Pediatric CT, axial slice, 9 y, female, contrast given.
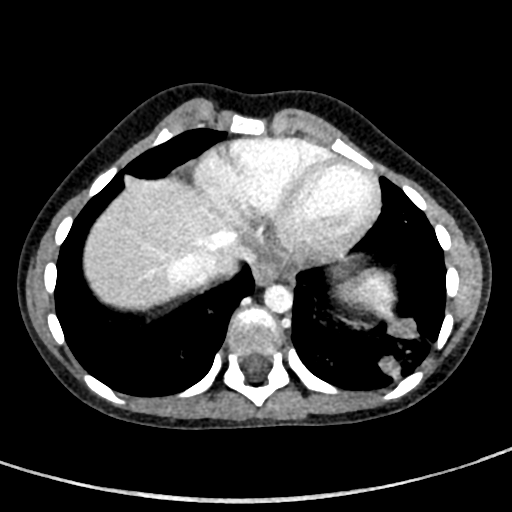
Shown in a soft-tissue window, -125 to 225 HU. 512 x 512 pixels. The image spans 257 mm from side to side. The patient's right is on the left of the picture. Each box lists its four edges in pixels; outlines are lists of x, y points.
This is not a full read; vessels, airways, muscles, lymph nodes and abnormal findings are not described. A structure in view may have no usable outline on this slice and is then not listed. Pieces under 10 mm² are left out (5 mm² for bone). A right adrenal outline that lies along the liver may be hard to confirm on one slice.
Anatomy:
Spinal canal: outline (250, 353) (262, 353) (266, 355) (271, 362) (271, 367) (266, 378) (260, 382) (252, 382) (247, 380) (239, 368) (239, 364) (242, 357). Right lung at outline (118, 175) (121, 188) (85, 228) (73, 264) (79, 295) (77, 300) (94, 318) (124, 336) (136, 334) (143, 341) (144, 336) (147, 339) (165, 332) (185, 314) (185, 309) (194, 308) (198, 302) (205, 306) (203, 318) (210, 319) (216, 314) (209, 304) (212, 295) (218, 298) (243, 279) (252, 285) (231, 310) (223, 340) (213, 354) (207, 372) (188, 387) (171, 393) (137, 395) (101, 381) (80, 362) (58, 318) (56, 283) (62, 245) (88, 203); outline (193, 130) (212, 130) (220, 133) (221, 136) (206, 147) (200, 149) (194, 155) (177, 163) (162, 175) (154, 177) (144, 175) (139, 177) (125, 170) (131, 162) (149, 150) (153, 150) (173, 138). Left lung at outline (299, 291) (307, 300) (309, 319) (312, 324) (329, 334) (343, 336) (348, 341) (352, 337) (357, 337) (374, 340) (379, 345) (379, 350) (373, 353) (377, 368) (373, 386) (345, 387) (340, 384) (342, 381) (340, 379) (330, 374) (323, 379) (308, 368) (294, 343) (292, 326) (294, 301) with a hole (326, 341) (329, 341) (332, 346) (332, 356) (336, 364) (330, 368) (321, 360) (314, 367) (311, 363) (313, 355) (308, 351) (310, 347) (308, 344) (316, 347); outline (383, 179) (398, 188) (423, 214) (441, 249) (445, 269) (443, 317) (437, 336) (432, 339) (420, 332) (419, 321) (414, 315) (420, 277) (410, 253) (392, 237) (388, 239) (378, 235) (374, 239) (370, 238) (372, 230) (380, 225) (378, 220) (385, 205) (382, 195). The heart is at outline (252, 136) (283, 136) (311, 142) (375, 174) (380, 208) (365, 233) (341, 255) (318, 265) (294, 263) (243, 236) (196, 189) (193, 168) (196, 160) (211, 147) (227, 140). The esophagus is at outline (264, 260) (274, 261) (279, 268) (279, 274) (272, 282) (266, 285) (258, 285) (252, 273) (252, 265). Liver at outline (164, 179) (181, 182) (193, 189) (233, 226) (240, 236) (237, 265) (226, 275) (147, 309) (127, 310) (104, 303) (94, 295) (84, 267) (84, 251) (92, 228) (129, 186). Spleen: outline (369, 268) (382, 268) (394, 277) (396, 284) (396, 296) (394, 300) (382, 306) (369, 308) (355, 308) (343, 302) (336, 294) (334, 287) (349, 277). The stomach is at outline (356, 257) (364, 259) (367, 262) (367, 265) (336, 284) (330, 285) (324, 276) (324, 269) (327, 266) (336, 262). Bones: left=44, top=264, right=55, bottom=291; left=48, top=315, right=63, bottom=342; left=56, top=218, right=71, bottom=243; left=85, top=376, right=119, bottom=402; left=90, top=169, right=115, bottom=194; left=156, top=130, right=170, bottom=143; outline (216, 357) (219, 358) (220, 365) (211, 383) (205, 389) (198, 393) (193, 395) (185, 395) (184, 393) (189, 388) (199, 382) (209, 372); outline (276, 354) (279, 354) (281, 356) (281, 362) (287, 375) (287, 382) (274, 390) (259, 405) (254, 403) (244, 394) (226, 383) (224, 377) (230, 364) (230, 357) (234, 356) (243, 376) (243, 382) (247, 386) (255, 388) (265, 386) (269, 382) (268, 376) (273, 367) (274, 356); outline (235, 116) (258, 120) (262, 123) (263, 130) (258, 134) (241, 133) (234, 131) (231, 127) (232, 120); outline (247, 310) (261, 310) (265, 312) (271, 318) (273, 325) (269, 326) (257, 322) (244, 323) (239, 316) (241, 313); outline (291, 350) (295, 352) (301, 363) (310, 373) (330, 385) (334, 391) (331, 393) (327, 393) (317, 391) (308, 387) (289, 363) (288, 354); outline (337, 140) (340, 140) (365, 158) (371, 164) (371, 167) (365, 167) (334, 150) (333, 144); left=387, top=373, right=421, bottom=398; left=404, top=186, right=425, bottom=208; left=436, top=226, right=450, bottom=249; left=438, top=316, right=452, bottom=346; left=446, top=268, right=458, bottom=295. The skin surface is at outline (187, 83) (215, 84) (244, 92) (308, 90) (332, 96) (366, 117) (439, 178) (465, 205) (487, 245) (491, 289) (483, 320) (471, 346) (456, 369) (435, 390) (401, 411) (354, 423) (171, 429) (132, 423) (102, 413) (76, 397) (55, 376) (35, 347) (18, 302) (18, 263) (26, 236) (63, 179) (115, 125) (148, 98) (167, 88).